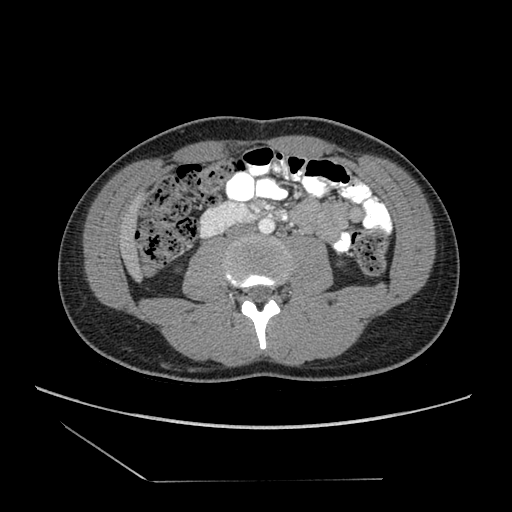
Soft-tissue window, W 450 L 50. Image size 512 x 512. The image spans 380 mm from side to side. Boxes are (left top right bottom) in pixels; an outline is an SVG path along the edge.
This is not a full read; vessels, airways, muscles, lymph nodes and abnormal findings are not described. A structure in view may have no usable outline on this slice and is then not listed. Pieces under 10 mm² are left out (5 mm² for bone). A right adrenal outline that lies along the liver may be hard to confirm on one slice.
Axial CT, male aged 15, IV and oral contrast given.
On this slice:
- Liver: outline M141 192H143L142 199L137 212L133 230L135 256L141 275L139 281H137L129 273L122 259L119 245V229L125 211L133 199Z
- Duodenum: outline M223 201L238 202L256 212L283 208L287 211L288 220L286 222H281L273 217L264 216L253 223H237L224 229L216 235L201 237L200 223L202 215Z
- Small intestine: outline M258 145L292 156L333 160L350 169L385 205L392 222L391 234L379 227H366L355 235L350 254L336 250L323 239L302 232L290 223L291 205L302 199L305 191L288 180L279 183V187L288 193L284 199H230L226 185L236 171L240 153Z
- Large intestine: outline M221 159L232 160L235 170L225 184L222 200L191 213L199 223L195 243L154 275L145 276L135 242L136 223L144 196L157 181L180 164Z; (354 229 389 276)
- Bones: outline M246 301L251 302L259 311L262 310L265 305L270 301L275 302L279 309L278 312L268 320L265 326L264 347L260 346L253 322L242 311V305Z; (244 276 270 286)
- Skin surface: outline M214 116L257 120L311 116L332 120L388 144L423 175L451 222L459 257V279L455 302L444 328L420 355L383 373L338 381H295L260 376L218 383H193L133 371L101 356L83 340L66 314L58 284L60 245L74 208L91 184L133 147L175 126Z